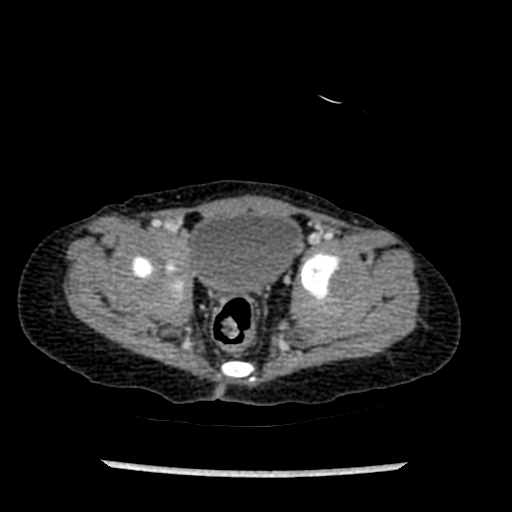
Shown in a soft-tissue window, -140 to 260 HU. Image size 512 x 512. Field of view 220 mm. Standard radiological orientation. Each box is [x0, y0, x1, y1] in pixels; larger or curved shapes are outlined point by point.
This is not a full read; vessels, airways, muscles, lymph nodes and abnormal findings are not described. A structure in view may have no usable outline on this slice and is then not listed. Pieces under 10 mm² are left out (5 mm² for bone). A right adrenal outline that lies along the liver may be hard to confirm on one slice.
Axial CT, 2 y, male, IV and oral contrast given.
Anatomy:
| Organ or tissue | Where |
|---|---|
| Right femoral head | [131, 256, 152, 278] |
| Urinary bladder | outline 241,214 284,217 300,231 301,245 295,258 278,277 261,289 236,291 216,287 200,277 194,264 194,227 206,218; about 12.9 cm² on this slice |
| Rectum | outline 233,294 249,296 256,301 257,305 255,338 251,346 241,354 229,353 219,348 211,335 211,320 215,308 225,297; about 4.3 cm² on this slice |
| Other bones | [222, 362, 253, 376]; outline 317,254 333,256 337,259 336,267 330,274 327,281 327,292 321,298 318,298 304,287 301,277 302,268 305,263 |
| Outer skin contour | outline 215,180 261,181 305,190 366,216 403,238 441,273 454,294 459,309 460,332 450,358 436,371 409,383 321,404 179,403 142,390 110,387 90,381 43,353 29,340 18,315 18,286 28,258 45,237 116,202 149,192 |